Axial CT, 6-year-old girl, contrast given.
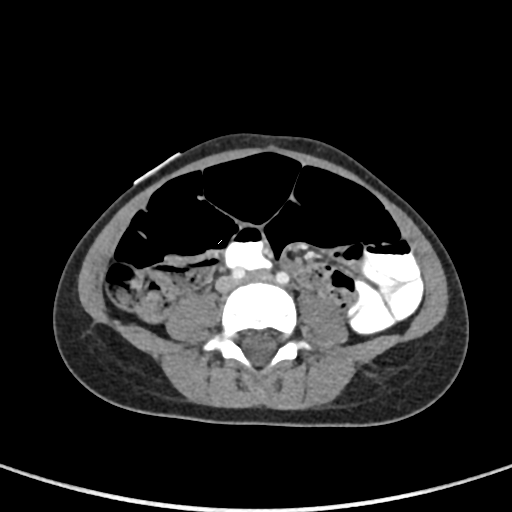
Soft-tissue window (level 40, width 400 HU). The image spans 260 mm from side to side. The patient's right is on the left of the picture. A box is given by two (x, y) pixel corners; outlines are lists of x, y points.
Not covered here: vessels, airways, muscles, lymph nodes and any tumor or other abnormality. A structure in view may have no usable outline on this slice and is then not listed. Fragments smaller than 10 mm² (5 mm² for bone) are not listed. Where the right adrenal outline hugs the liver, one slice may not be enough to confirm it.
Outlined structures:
The large bowel is at outline (262, 150) (279, 152) (343, 174) (382, 201) (384, 210) (381, 216) (369, 233) (356, 243) (334, 249) (291, 243) (287, 248) (288, 258) (295, 263) (324, 262) (348, 273) (357, 289) (350, 306) (340, 312) (317, 292) (299, 284) (271, 256) (262, 230) (238, 217) (235, 219) (239, 229) (220, 253) (212, 281) (179, 296) (160, 322) (148, 323) (117, 306) (106, 293) (105, 274) (126, 223) (153, 191) (177, 174) (198, 168) (203, 171) (211, 164). Small bowel at outline (244, 226) (254, 226) (261, 232) (263, 239) (263, 253) (272, 263) (271, 269) (261, 268) (250, 271) (239, 265) (231, 268) (228, 268) (226, 265) (226, 251) (233, 239); outline (387, 208) (413, 247) (422, 276) (423, 292) (419, 305) (411, 314) (376, 333) (361, 334) (353, 330) (347, 319) (347, 313) (359, 294) (356, 273) (329, 253) (361, 243) (373, 231). The bone is at outline (249, 284) (269, 284) (283, 290) (293, 303) (295, 324) (289, 332) (270, 326) (249, 327) (236, 331) (230, 339) (243, 354) (246, 360) (244, 363) (232, 357) (225, 357) (217, 347) (208, 349) (206, 345) (211, 340) (224, 338) (222, 315) (226, 302) (235, 290); (273, 343)-(297, 362). Body surface (skin): outline (242, 133) (309, 138) (340, 150) (405, 201) (435, 233) (451, 259) (462, 287) (468, 317) (468, 340) (456, 377) (429, 406) (398, 421) (360, 427) (208, 423) (149, 415) (116, 406) (87, 389) (66, 366) (54, 336) (54, 300) (64, 267) (84, 234) (132, 184) (165, 160) (213, 138).